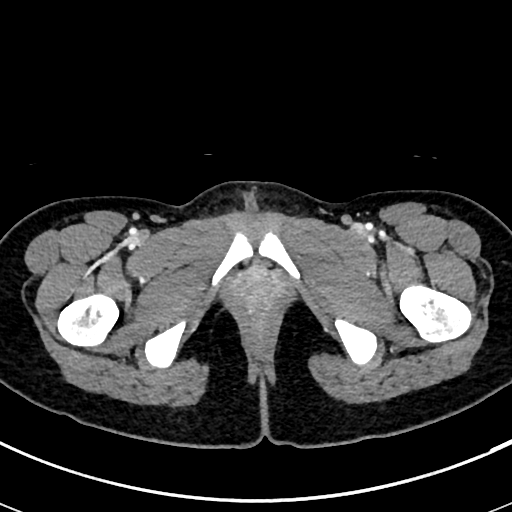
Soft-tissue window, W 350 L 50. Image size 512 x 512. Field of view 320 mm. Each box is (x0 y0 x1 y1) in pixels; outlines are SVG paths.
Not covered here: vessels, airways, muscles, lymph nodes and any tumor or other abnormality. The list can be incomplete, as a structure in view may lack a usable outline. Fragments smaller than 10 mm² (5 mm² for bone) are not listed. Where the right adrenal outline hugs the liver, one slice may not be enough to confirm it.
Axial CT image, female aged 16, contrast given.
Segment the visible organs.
- Right proximal femur: outline M93 294H103L113 299L119 308V316L103 342L91 347L72 345L65 341L57 330L58 316L72 302Z
- Left proximal femur: outline M408 285L430 287L463 302L471 312L469 329L451 341H424L419 336L415 326L403 316L399 309L400 294Z
- Other bones: outline M182 321L185 323V325L171 363L166 367L152 365L148 361L145 354L146 343L150 339L163 333Z; outline M238 233L242 234L246 238L247 242L251 247L252 254L235 263L215 284H213L212 278L223 261L234 238Z; outline M270 232L277 237L283 246L299 273L298 278L294 277L277 261L270 257L262 255L259 252V247L262 241L265 236Z; outline M337 319L346 321L356 327L367 330L375 336L376 349L373 355L365 363L358 364L351 358L335 325V321Z
- Skin surface: outline M235 180L276 182L336 202L389 190H439L469 198L490 211L511 230L510 387L465 411L413 431L319 449L289 447L268 441L244 449L160 445L87 427L46 411L1 387L2 234L31 212L59 200L85 196H134L178 204L212 186Z